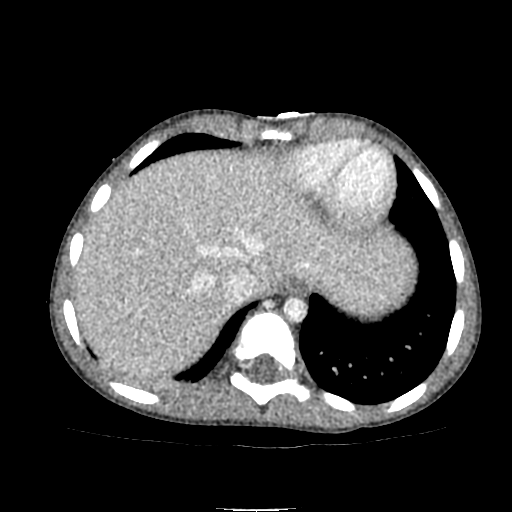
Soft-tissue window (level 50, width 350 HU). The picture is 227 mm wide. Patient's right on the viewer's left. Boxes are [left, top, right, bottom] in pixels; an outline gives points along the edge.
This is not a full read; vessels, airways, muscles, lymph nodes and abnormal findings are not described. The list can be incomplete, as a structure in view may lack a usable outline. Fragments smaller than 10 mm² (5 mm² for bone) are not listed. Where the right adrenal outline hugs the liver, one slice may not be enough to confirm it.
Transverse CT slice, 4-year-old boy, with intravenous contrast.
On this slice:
The liver is at outline 246,150 273,152 277,157 277,172 289,193 332,230 364,235 382,226 402,239 416,262 416,277 411,290 392,310 364,316 342,308 305,279 289,276 238,306 205,352 182,369 163,375 144,375 109,364 84,337 75,303 78,265 94,220 121,188 158,163 195,153. Right lung at outline 184,132 210,134 218,138 223,138 240,144 231,148 187,151 160,159 144,167 139,167 163,142 172,136; outline 253,302 255,302 256,305 246,314 231,345 216,366 198,381 191,382 179,379 177,375 195,363 210,348 228,319 237,310. The spinal canal is at [249, 355, 277, 384]. The heart is at outline 342,137 374,141 388,152 393,162 395,189 391,207 376,227 364,233 342,232 327,224 298,200 278,169 278,161 289,149. Esophagus: [284, 280, 307, 294]. Left lung: outline 397,158 411,171 441,223 455,279 455,308 445,348 433,370 422,381 388,401 355,403 323,389 314,380 300,352 300,329 314,294 348,320 368,325 389,318 406,306 414,295 420,262 414,246 390,218 398,188. Bones at [63, 300, 79, 343]; [70, 234, 83, 265]; [91, 185, 110, 212]; [110, 382, 157, 403]; outline 154,141 158,143 154,149 138,164 134,167 130,167 129,164 132,159; outline 235,373 241,374 250,382 260,385 273,384 286,379 294,379 298,385 302,386 308,391 309,396 306,399 300,401 293,394 279,393 270,398 265,403 259,404 249,394 233,385 231,382 231,377; [236, 312, 295, 369]; [262, 130, 291, 139]; [324, 393, 354, 411]; [388, 384, 425, 411]; [414, 168, 439, 206]; [447, 310, 464, 354]; [450, 241, 463, 282]. Skin surface: outline 198,110 227,110 253,115 289,112 352,114 387,128 409,148 438,185 457,219 471,255 479,290 480,330 475,350 463,372 444,393 419,411 391,423 341,434 315,434 273,427 191,425 156,419 107,399 74,371 55,339 49,307 52,273 66,229 86,193 118,155 162,122.